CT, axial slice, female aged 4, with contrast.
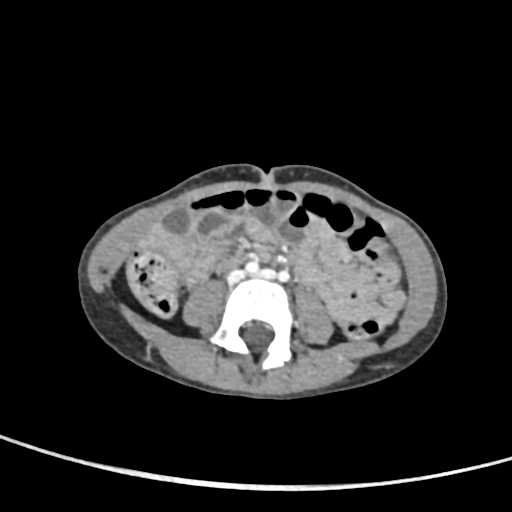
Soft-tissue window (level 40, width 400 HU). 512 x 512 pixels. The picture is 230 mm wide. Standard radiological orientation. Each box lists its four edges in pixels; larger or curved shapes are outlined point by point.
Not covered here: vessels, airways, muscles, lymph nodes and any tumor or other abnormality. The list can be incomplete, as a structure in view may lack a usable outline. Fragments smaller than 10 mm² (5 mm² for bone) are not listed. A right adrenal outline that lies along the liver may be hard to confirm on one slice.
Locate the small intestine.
Outline (246, 187) (295, 191) (302, 207) (323, 221) (353, 255) (388, 245) (402, 266) (398, 285) (407, 298) (394, 322) (389, 325) (368, 316) (337, 324) (315, 291) (297, 279) (289, 259) (288, 244) (266, 243) (240, 236) (237, 246) (250, 259) (189, 289) (183, 273) (168, 256) (138, 243) (170, 209) (206, 194).
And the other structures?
Large intestine: outline (136, 247) (153, 250) (162, 255) (177, 268) (183, 279) (185, 285) (183, 297) (174, 315) (169, 319) (161, 319) (150, 312) (137, 300) (129, 287) (125, 273) (126, 258) (129, 251); outline (308, 191) (325, 194) (349, 204) (353, 207) (358, 218) (369, 216) (378, 221) (387, 234) (389, 242) (366, 247) (358, 253) (350, 251) (346, 240) (342, 236) (338, 235) (323, 219) (304, 207) (301, 196) (304, 192); left=342, top=318, right=383, bottom=340
Bones: outline (252, 280) (276, 284) (286, 295) (287, 308) (291, 316) (290, 356) (280, 366) (263, 367) (269, 355) (268, 348) (275, 337) (273, 327) (266, 321) (252, 318) (238, 327) (237, 334) (245, 344) (246, 353) (231, 351) (211, 340) (222, 324) (226, 304) (233, 291) (241, 283)
Skin surface: outline (228, 164) (260, 167) (304, 165) (327, 170) (415, 222) (432, 243) (446, 284) (443, 323) (425, 353) (401, 371) (368, 385) (312, 397) (260, 399) (212, 393) (178, 383) (129, 361) (112, 349) (88, 321) (80, 300) (78, 265) (87, 242) (105, 221) (118, 212) (199, 172)